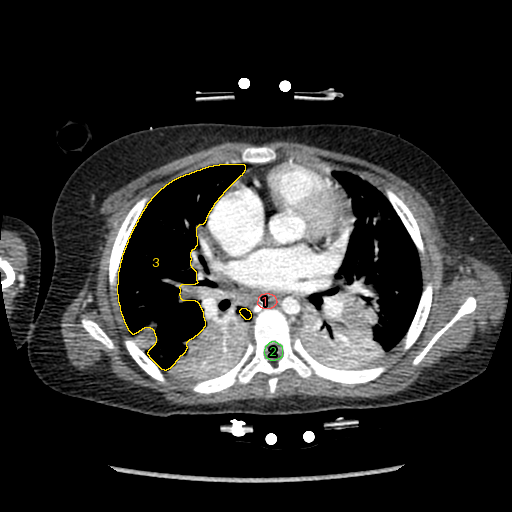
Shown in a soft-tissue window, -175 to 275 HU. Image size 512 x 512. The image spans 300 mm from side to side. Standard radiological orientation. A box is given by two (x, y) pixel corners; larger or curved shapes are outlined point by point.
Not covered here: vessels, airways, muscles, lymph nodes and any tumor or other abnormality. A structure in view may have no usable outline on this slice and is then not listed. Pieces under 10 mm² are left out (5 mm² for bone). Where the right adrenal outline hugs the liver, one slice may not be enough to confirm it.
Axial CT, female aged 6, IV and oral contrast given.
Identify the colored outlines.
1: esophagus
2: vertebral canal
3: right lung
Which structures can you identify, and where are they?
Right lung: outline (219, 164) (244, 164) (245, 170) (214, 204) (205, 222) (196, 228) (197, 245) (190, 253) (190, 264) (196, 271) (198, 282) (179, 287) (183, 300) (199, 303) (205, 326) (186, 343) (185, 352) (175, 363) (164, 370) (147, 354) (156, 341) (154, 331) (145, 327) (132, 334) (121, 314) (117, 284) (122, 254) (142, 211) (161, 188) (180, 176); (239, 308)-(251, 319); area 44.7 cm²
Heart: outline (286, 160) (309, 164) (334, 178) (347, 196) (353, 223) (343, 258) (328, 277) (303, 289) (264, 290) (242, 283) (224, 265) (210, 238) (208, 219) (221, 196) (244, 173) (263, 164); area 50.8 cm²
Esophagus: (257, 293)-(277, 308)
Vertebral canal: (264, 341)-(282, 360)
Left lung: outline (335, 171) (351, 172) (381, 191) (419, 255) (421, 295) (406, 333) (388, 350) (374, 339) (373, 330) (379, 311) (374, 290) (360, 279) (348, 283) (337, 276) (355, 217) (350, 199) (333, 175); area 29.5 cm²
Bone: (0, 259)-(14, 287); outline (84, 320) (95, 323) (111, 341) (112, 347) (107, 346) (102, 341) (96, 339) (91, 335) (83, 325); outline (142, 200) (144, 200) (143, 207) (127, 237) (127, 240) (123, 247) (119, 262) (114, 273) (114, 279) (113, 281) (111, 281) (108, 268) (109, 259) (115, 239) (127, 215); outline (130, 341) (133, 341) (137, 347) (156, 366) (161, 375) (161, 380) (151, 376) (133, 358) (127, 347) (127, 343); outline (249, 345) (253, 347) (253, 350) (240, 366) (236, 373) (234, 381) (230, 386) (225, 389) (209, 393) (203, 393) (195, 389) (202, 382) (219, 377) (224, 373) (223, 370) (229, 371) (238, 364) (245, 355); outline (264, 310) (278, 312) (284, 316) (292, 353) (306, 366) (310, 365) (294, 348) (298, 342) (303, 350) (323, 365) (346, 370) (380, 368) (381, 371) (368, 381) (345, 384) (321, 377) (311, 367) (310, 374) (305, 377) (292, 367) (277, 370) (284, 351) (282, 345) (273, 340) (264, 346) (263, 356) (274, 370) (269, 373) (257, 371) (248, 381) (241, 382) (238, 376) (256, 354) (254, 327) (258, 315); (243, 147)-(275, 161); (269, 378)-(277, 391); outline (389, 192) (392, 193) (406, 206) (416, 221) (423, 246) (421, 248) (416, 244) (395, 209) (388, 196); outline (428, 288) (431, 289) (431, 305) (429, 308) (429, 312) (418, 336) (413, 343) (407, 347) (406, 341) (408, 338) (408, 332) (418, 309) (420, 300); outline (470, 297) (475, 300) (476, 304) (473, 311) (466, 313) (457, 319) (433, 343) (421, 360) (417, 363) (414, 363) (416, 357) (426, 347) (431, 339) (452, 320) (466, 300)
Body surface (skin): outline (190, 123) (364, 126) (398, 136) (430, 156) (511, 251) (510, 298) (483, 369) (464, 384) (422, 401) (359, 411) (241, 418) (146, 415) (65, 395) (42, 381) (25, 351) (17, 345) (5, 295) (1, 292) (1, 222) (22, 220) (38, 238) (40, 274) (32, 316) (35, 320) (49, 292) (55, 268) (55, 242) (51, 231) (54, 208) (72, 173) (90, 154) (122, 136) (149, 128)